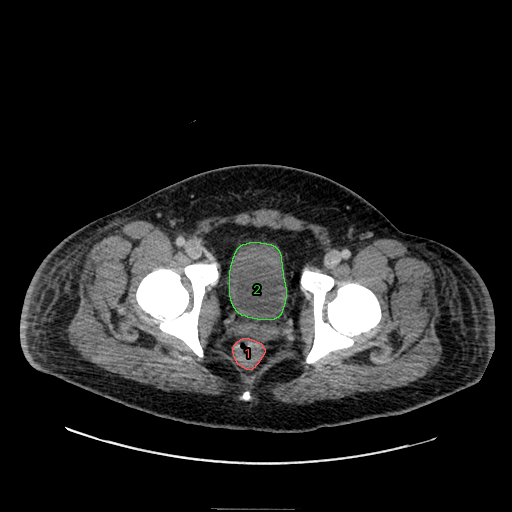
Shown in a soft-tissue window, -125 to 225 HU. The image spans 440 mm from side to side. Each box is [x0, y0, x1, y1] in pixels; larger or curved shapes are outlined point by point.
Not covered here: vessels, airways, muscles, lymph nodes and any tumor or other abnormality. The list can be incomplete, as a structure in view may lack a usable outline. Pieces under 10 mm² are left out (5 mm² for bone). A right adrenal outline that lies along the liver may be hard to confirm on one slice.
Axial CT, male aged 15, IV and oral contrast given.
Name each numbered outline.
1: rectum
2: bladder
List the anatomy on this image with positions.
Bladder: outline 249,242 271,244 279,250 281,255 286,298 281,314 274,319 257,319 241,315 235,310 230,300 229,270 232,258 240,245; area 28.5 cm². Rectum: [232, 338, 265, 369]; area 5.8 cm². The head of the right femur is at [136, 270, 188, 321]; area 14.7 cm². Head of the left femur at [328, 283, 380, 337]; area 15.4 cm². Remaining bones at outline 193,264 214,264 218,273 216,280 204,287 204,294 198,314 197,338 202,350 201,356 195,353 182,340 166,333 159,327 162,322 168,322 175,319 183,312 189,313 192,310 193,289 191,281 184,269 188,265; [243, 392, 249, 399]; outline 305,271 320,273 333,279 333,285 325,293 322,306 322,320 338,332 353,340 353,343 350,346 330,351 310,363 307,362 306,359 314,342 314,295 301,284 302,275. The body surface (skin) is at outline 241,164 289,166 329,178 365,199 400,230 443,244 461,255 485,284 495,318 493,350 477,381 456,393 399,415 302,433 274,433 207,427 157,417 39,371 28,362 20,344 22,305 37,268 55,246 83,226 171,184 202,172.